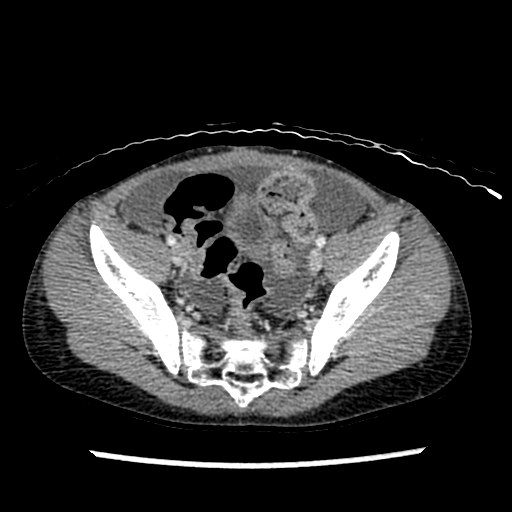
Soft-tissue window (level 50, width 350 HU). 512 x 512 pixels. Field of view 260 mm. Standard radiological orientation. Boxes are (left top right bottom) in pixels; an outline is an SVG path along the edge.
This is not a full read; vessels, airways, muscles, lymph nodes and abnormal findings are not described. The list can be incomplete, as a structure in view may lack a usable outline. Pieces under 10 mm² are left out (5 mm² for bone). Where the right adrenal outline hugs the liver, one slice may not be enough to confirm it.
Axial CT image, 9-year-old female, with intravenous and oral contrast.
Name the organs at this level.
Large bowel and bladder.
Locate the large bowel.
Outline M202 169L223 172L234 181L236 191L221 214L222 227L244 256L263 265L268 281V296L256 304L249 315L256 331L252 336H243L233 330L224 286L218 280L203 279L197 275L180 237L164 224L160 216V202L170 188L187 173Z; outline M277 170H294L308 174L312 177L317 188V193L309 200L308 204L318 221V228L312 242L307 246L301 247L293 243L282 229L280 219L265 213L256 202L260 184L268 175Z; (270 238 296 278).
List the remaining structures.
Bladder: (224 194 277 257)
Bone: outline M92 225L101 230L114 251L130 267L154 283L161 292L177 325L180 363L176 373L169 370L129 308L98 271L91 250Z; outline M184 331L202 342L198 357L200 361L206 363L219 361L226 356L228 352L223 347L225 342L248 340L264 344L260 351L266 360H278L285 364L294 356L293 352L296 348L294 345L302 344L305 340V363L299 369L301 378L296 385L283 388L272 386L253 397L246 405H238L222 385L213 383L202 385L189 379V366L184 362L182 350Z with a hole M238 361L250 362L255 372L262 373L264 384L261 388L254 387L256 382L248 384L249 392L244 395L224 380L225 377L222 375L229 369L232 371Z; outline M390 232L398 235L399 242L389 279L346 330L349 334L337 340L333 346L334 351L330 352L322 367L312 374L309 366L311 337L332 290L338 282L359 267Z
Body surface (skin): outline M214 143L268 144L317 153L409 202L425 215L453 254L470 308L472 330L469 351L461 369L449 383L417 401L330 424L223 427L165 421L114 407L64 389L37 368L24 342L23 302L35 260L57 222L72 205L88 194L177 152Z